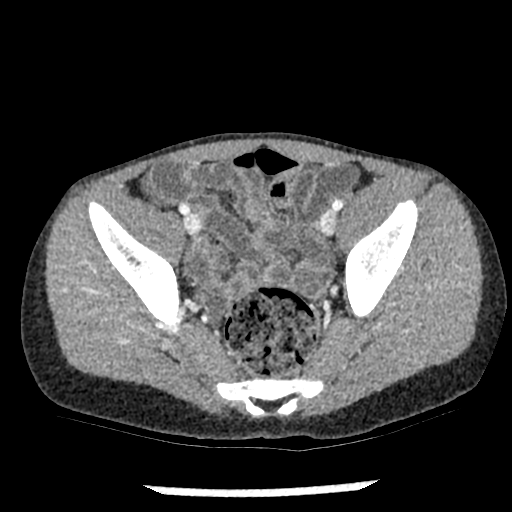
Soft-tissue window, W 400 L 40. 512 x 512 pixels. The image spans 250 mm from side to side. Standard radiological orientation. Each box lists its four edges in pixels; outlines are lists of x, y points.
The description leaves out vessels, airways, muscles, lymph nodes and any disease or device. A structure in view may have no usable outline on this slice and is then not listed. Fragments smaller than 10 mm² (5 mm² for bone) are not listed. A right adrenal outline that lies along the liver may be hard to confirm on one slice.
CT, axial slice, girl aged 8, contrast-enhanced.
Outlined structures:
Small intestine: outline (260, 146) (304, 162) (353, 164) (359, 169) (359, 178) (350, 191) (332, 198) (317, 220) (320, 231) (332, 243) (337, 257) (335, 273) (322, 304) (317, 306) (288, 285) (259, 284) (231, 301) (223, 311) (219, 329) (214, 329) (207, 323) (206, 313) (184, 268) (186, 247) (201, 233) (202, 219) (185, 201) (170, 207) (151, 200) (146, 192) (145, 175) (154, 163) (162, 159) (184, 163) (212, 162) with a hole (203, 189) (234, 190) (237, 197) (233, 209) (252, 222) (256, 218) (258, 225) (248, 229) (223, 206) (222, 196) (203, 193) with a hole (266, 197) (279, 208) (291, 210) (293, 219) (286, 227) (270, 215)
Rectum: outline (264, 285) (282, 286) (297, 292) (309, 302) (318, 317) (319, 345) (310, 365) (299, 375) (252, 378) (239, 367) (226, 346) (223, 333) (226, 310)
Bones: outline (91, 202) (102, 206) (136, 241) (171, 266) (177, 284) (178, 310) (182, 312) (178, 316) (180, 319) (176, 323) (175, 331) (165, 326) (157, 326) (161, 321) (147, 308) (109, 260) (92, 226) (89, 216); outline (255, 379) (320, 381) (322, 388) (317, 394) (307, 398) (299, 391) (294, 391) (274, 399) (249, 396) (248, 399) (263, 411) (262, 414) (258, 415) (249, 412) (246, 409) (246, 404) (242, 400) (231, 400) (222, 397) (217, 388) (219, 383) (232, 384) (252, 381); left=278, top=399, right=296, bottom=414; outline (408, 200) (411, 200) (417, 209) (416, 224) (409, 247) (377, 303) (367, 314) (358, 316) (349, 302) (345, 285) (347, 257) (353, 247) (379, 227) (400, 202)
Skin surface: outline (222, 133) (293, 133) (413, 160) (440, 172) (472, 201) (495, 243) (508, 300) (489, 358) (469, 390) (439, 408) (352, 437) (249, 441) (199, 440) (137, 429) (68, 410) (42, 391) (24, 354) (21, 301) (33, 248) (59, 200) (72, 185) (90, 174) (180, 142)